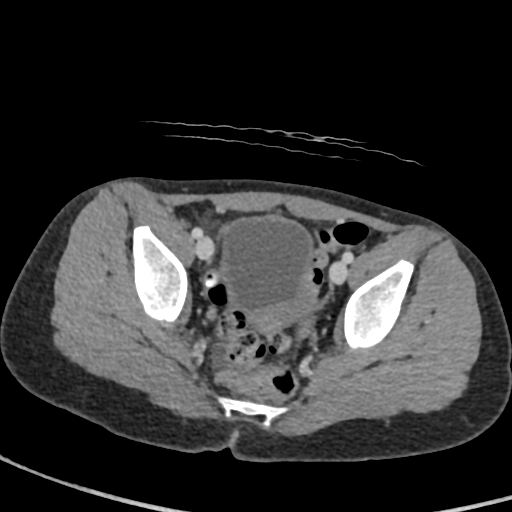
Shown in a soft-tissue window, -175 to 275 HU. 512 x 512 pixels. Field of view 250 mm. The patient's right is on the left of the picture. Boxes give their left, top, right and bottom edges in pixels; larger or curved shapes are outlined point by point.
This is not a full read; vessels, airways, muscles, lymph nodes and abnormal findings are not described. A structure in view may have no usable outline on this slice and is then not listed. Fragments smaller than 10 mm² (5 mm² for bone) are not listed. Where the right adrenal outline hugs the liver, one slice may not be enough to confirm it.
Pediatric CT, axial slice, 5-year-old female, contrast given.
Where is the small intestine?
At left=201, top=209, right=219, bottom=229; left=203, top=270, right=228, bottom=307; 2.2 cm².
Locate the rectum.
At left=214, top=365, right=298, bottom=401; 5.6 cm².
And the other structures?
- Large intestine: outline (227, 308) (234, 308) (243, 312) (248, 327) (255, 330) (262, 341) (269, 336) (281, 332) (290, 336) (291, 345) (283, 353) (268, 353) (256, 365) (226, 360) (224, 353) (225, 343) (215, 334) (215, 327) (220, 312); outline (348, 220) (358, 220) (368, 225) (371, 230) (369, 237) (358, 246) (345, 246) (327, 254) (329, 260) (324, 268) (324, 278) (315, 304) (309, 312) (294, 321) (292, 310) (304, 292) (312, 253) (318, 246) (314, 228) (326, 228); 11.9 cm²
- Urinary bladder: outline (254, 217) (291, 220) (300, 224) (310, 237) (311, 253) (303, 289) (296, 302) (288, 308) (251, 313) (237, 306) (228, 291) (223, 272) (224, 231) (236, 220); 17.4 cm²
- Uterus and cervix: left=248, top=312, right=291, bottom=334; 1.7 cm²
- Bones: outline (139, 226) (148, 226) (150, 231) (178, 259) (186, 273) (187, 287) (184, 302) (180, 312) (172, 321) (159, 320) (150, 316) (145, 311) (136, 290) (133, 234) (135, 228); outline (224, 398) (228, 400) (249, 402) (273, 408) (285, 408) (285, 410) (273, 416) (269, 420) (268, 425) (266, 425) (265, 422) (267, 416) (264, 413) (245, 413) (237, 409) (230, 409) (229, 415) (227, 415) (226, 409) (220, 401) (220, 399); outline (400, 260) (412, 264) (413, 269) (393, 325) (377, 343) (368, 347) (351, 347) (344, 333) (344, 316) (348, 301) (359, 287)
- Skin surface: outline (127, 177) (256, 179) (303, 184) (357, 196) (435, 222) (478, 258) (510, 320) (510, 405) (482, 433) (442, 451) (350, 463) (261, 463) (225, 453) (187, 453) (140, 443) (42, 401) (28, 392) (1, 364) (1, 305) (57, 213) (80, 193) (104, 182)